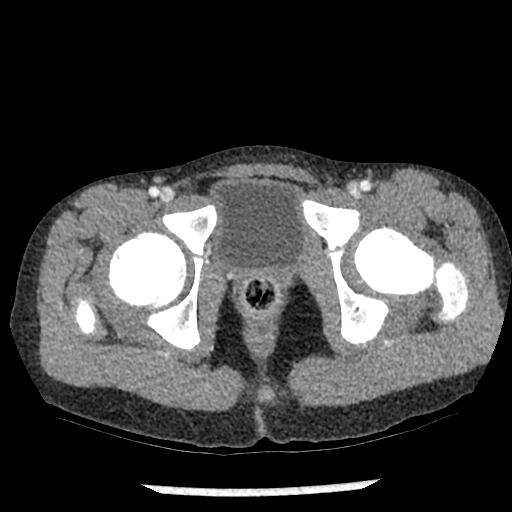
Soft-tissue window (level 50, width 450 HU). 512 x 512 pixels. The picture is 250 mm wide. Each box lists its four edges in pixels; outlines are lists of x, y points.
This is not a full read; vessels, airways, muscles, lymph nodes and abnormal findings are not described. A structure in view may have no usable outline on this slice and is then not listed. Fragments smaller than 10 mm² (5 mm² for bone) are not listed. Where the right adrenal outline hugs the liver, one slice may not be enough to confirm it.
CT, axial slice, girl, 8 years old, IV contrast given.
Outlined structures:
- Right femoral head: left=75, top=298, right=95, bottom=333; outline (143, 232) (157, 232) (167, 236) (179, 247) (185, 260) (185, 283) (178, 296) (163, 306) (130, 305) (118, 298) (109, 284) (108, 269) (115, 250) (128, 238)
- Urinary bladder: outline (227, 179) (269, 180) (295, 184) (300, 188) (306, 247) (296, 267) (236, 268) (224, 267) (220, 263) (214, 249) (218, 213) (211, 188)
- Uterus and cervix: left=235, top=268, right=290, bottom=280
- Rectum: left=238, top=278, right=283, bottom=320
- Left proximal femur: outline (378, 228) (400, 232) (426, 252) (436, 264) (449, 261) (460, 270) (466, 282) (468, 298) (465, 309) (455, 320) (441, 323) (433, 318) (443, 306) (442, 296) (434, 284) (415, 294) (394, 294) (374, 291) (361, 278) (354, 262) (356, 248) (366, 235)
- Other bones: outline (205, 206) (214, 208) (216, 219) (213, 229) (204, 242) (200, 256) (202, 265) (195, 303) (199, 341) (193, 347) (184, 349) (162, 337) (149, 325) (148, 320) (151, 315) (182, 301) (194, 283) (195, 255) (179, 237) (167, 228) (163, 218) (168, 214) (190, 212); outline (306, 200) (355, 210) (358, 213) (358, 226) (341, 247) (342, 254) (339, 261) (341, 275) (353, 292) (381, 300) (387, 307) (387, 313) (379, 330) (363, 343) (350, 342) (342, 335) (340, 302) (330, 250) (326, 240) (304, 216) (303, 203)
- Outer skin contour: outline (256, 145) (294, 148) (350, 162) (420, 164) (465, 180) (486, 198) (510, 237) (510, 301) (491, 354) (472, 388) (441, 410) (365, 437) (325, 443) (260, 443) (241, 448) (196, 447) (143, 437) (82, 419) (49, 402) (28, 371) (11, 324) (12, 299) (20, 263) (40, 220) (60, 200) (97, 180) (175, 166) (221, 150)